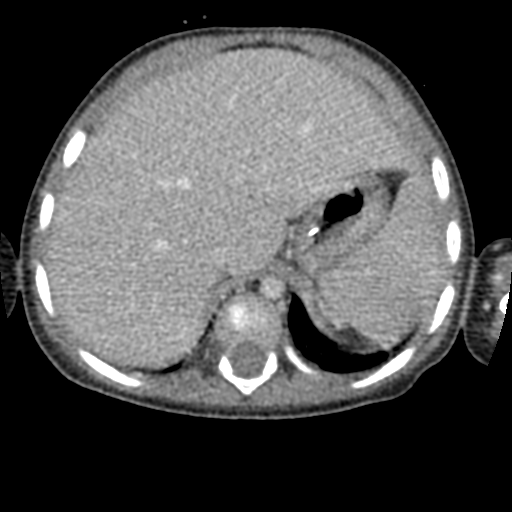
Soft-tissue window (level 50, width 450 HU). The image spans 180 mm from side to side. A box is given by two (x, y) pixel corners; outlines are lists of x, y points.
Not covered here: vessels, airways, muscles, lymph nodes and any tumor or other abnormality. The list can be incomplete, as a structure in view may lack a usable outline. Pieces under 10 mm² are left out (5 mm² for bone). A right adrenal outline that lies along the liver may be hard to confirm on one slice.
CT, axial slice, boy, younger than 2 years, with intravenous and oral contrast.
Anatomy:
- Liver: outline (248, 48) (279, 48) (310, 54) (354, 77) (401, 128) (412, 144) (421, 168) (418, 171) (372, 171) (324, 193) (302, 214) (290, 218) (285, 238) (268, 264) (255, 271) (226, 275) (215, 284) (207, 302) (201, 334) (191, 349) (175, 363) (140, 367) (100, 359) (74, 342) (64, 331) (46, 273) (46, 243) (64, 180) (88, 137) (126, 94) (172, 69)
- Vertebral canal: (225, 338)-(268, 377)
- Left lung: outline (293, 296) (300, 299) (313, 324) (329, 338) (360, 353) (384, 351) (387, 354) (386, 357) (372, 367) (348, 373) (327, 371) (309, 361) (294, 345) (287, 325) (287, 313)
- Stomach: outline (371, 174) (378, 177) (389, 191) (388, 211) (380, 226) (369, 238) (330, 266) (304, 273) (294, 249) (294, 231) (301, 217) (319, 198)
- Left adrenal: outline (308, 283) (311, 284) (317, 290) (321, 299) (338, 316) (343, 324) (332, 323) (324, 316) (316, 300) (308, 289)
- Spleen: outline (416, 173) (429, 177) (441, 206) (450, 272) (436, 298) (403, 335) (392, 342) (379, 341) (357, 330) (330, 306) (322, 296) (314, 275) (329, 270) (377, 233) (391, 213) (401, 182)
- Bone: (36, 264)-(53, 314); (40, 194)-(54, 229); (63, 131)-(85, 167); outline (80, 350) (89, 353) (120, 373) (128, 377) (134, 378) (139, 381) (140, 384) (136, 386) (126, 385) (100, 373) (94, 369) (81, 356); outline (271, 352) (275, 355) (276, 358) (275, 370) (267, 379) (248, 394) (244, 393) (227, 379) (219, 368) (220, 361) (222, 357) (225, 356) (231, 366) (232, 373) (236, 377) (248, 380) (256, 378) (262, 374) (268, 356); (230, 305)-(249, 329); (287, 348)-(311, 372); outline (410, 348) (412, 348) (413, 351) (408, 360) (400, 368) (381, 379) (367, 385) (359, 387) (353, 386) (354, 383) (361, 381) (374, 374) (402, 352); (429, 285)-(454, 331); (432, 158)-(449, 199); (446, 221)-(460, 262)
- Body surface (skin): outline (207, 26) (300, 26) (333, 30) (372, 46) (405, 74) (429, 108) (449, 146) (477, 231) (488, 239) (510, 239) (511, 282) (507, 303) (510, 312) (485, 351) (453, 352) (405, 391) (389, 399) (335, 413) (288, 419) (221, 419) (151, 409) (88, 389) (66, 377) (51, 363) (22, 316) (1, 300) (1, 238) (19, 226) (54, 141) (94, 84) (115, 63) (138, 47) (168, 34)